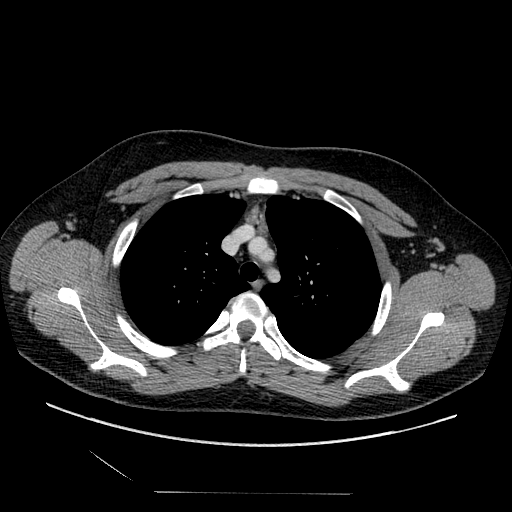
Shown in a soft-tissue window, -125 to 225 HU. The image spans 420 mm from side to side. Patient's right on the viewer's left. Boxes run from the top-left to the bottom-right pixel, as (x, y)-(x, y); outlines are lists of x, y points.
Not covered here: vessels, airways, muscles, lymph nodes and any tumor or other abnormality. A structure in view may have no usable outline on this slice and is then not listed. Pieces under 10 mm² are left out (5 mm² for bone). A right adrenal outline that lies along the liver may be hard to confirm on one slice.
Axial CT image, 15-year-old boy, with intravenous and oral contrast.
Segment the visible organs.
- Spinal canal: (236, 320)-(255, 337)
- Right lung: outline (205, 194) (221, 194) (244, 204) (219, 247) (235, 261) (238, 274) (250, 262) (257, 267) (257, 276) (247, 282) (249, 286) (244, 291) (228, 299) (216, 319) (198, 337) (183, 343) (160, 343) (136, 324) (124, 304) (120, 283) (122, 261) (134, 239) (161, 208) (181, 198); 93.3 cm²
- Left lung: outline (275, 196) (326, 202) (350, 216) (369, 243) (379, 276) (377, 308) (369, 326) (338, 353) (326, 357) (301, 353) (282, 334) (276, 315) (262, 298) (265, 286) (277, 284) (282, 279) (278, 248) (266, 220) (268, 201); 94.5 cm²
- Thymus: outline (258, 199) (260, 199) (262, 203) (263, 215) (266, 226) (265, 231) (257, 223) (253, 221) (243, 220) (248, 214) (255, 201); 2.6 cm²
- Esophagus: (251, 280)-(264, 291)
- Bones: outline (62, 287) (70, 288) (75, 291) (79, 298) (81, 310) (85, 317) (85, 321) (80, 311) (74, 305) (62, 302) (58, 298) (58, 291); (90, 330)-(95, 336); outline (98, 340) (110, 351) (139, 362) (145, 369) (145, 375) (142, 375) (127, 365) (119, 363) (111, 364) (104, 368) (93, 368) (91, 365) (99, 360) (104, 351); outline (133, 222) (135, 222) (135, 230) (133, 232) (133, 235) (119, 261) (114, 263) (114, 250) (118, 239) (123, 230); outline (119, 316) (138, 334) (156, 345) (171, 349) (174, 353) (168, 356) (159, 357) (149, 354) (140, 349) (122, 331) (118, 322); outline (197, 184) (200, 185) (202, 190) (201, 192) (184, 195) (180, 197) (175, 196) (176, 193) (183, 188) (189, 186) (191, 187); outline (245, 294) (253, 294) (262, 301) (266, 309) (261, 318) (263, 323) (270, 316) (273, 317) (280, 334) (292, 348) (303, 356) (329, 367) (324, 371) (308, 369) (281, 354) (276, 359) (258, 340) (251, 339) (256, 326) (249, 319) (238, 322) (236, 331) (239, 340) (237, 343) (226, 342) (206, 349) (204, 347) (205, 340) (225, 331) (230, 323) (227, 322) (214, 331) (207, 331) (222, 312) (226, 311) (231, 314) (233, 305) with a hole (263, 329) (273, 337) (277, 342) (276, 345) (265, 336); (240, 350)-(245, 371); (248, 178)-(277, 192); outline (328, 190) (336, 194) (349, 206) (353, 207) (356, 210) (359, 219) (358, 220) (340, 206) (326, 200) (323, 194); outline (430, 312) (442, 313) (444, 316) (442, 323) (437, 326) (428, 326) (425, 328) (418, 336) (413, 345) (398, 360) (395, 366) (398, 376) (407, 383) (407, 388) (397, 389) (383, 375) (365, 376) (356, 380) (349, 386) (346, 386) (346, 382) (354, 374) (381, 367) (395, 359) (403, 352) (417, 335) (423, 317); outline (386, 284) (389, 284) (391, 289) (391, 300) (389, 310) (385, 321) (379, 331) (377, 333) (373, 333) (374, 323) (378, 313) (382, 291)
- Skin surface: outline (172, 129) (209, 132) (264, 146) (329, 146) (364, 150) (391, 158) (420, 175) (455, 208) (486, 231) (510, 259) (509, 295) (497, 338) (481, 374) (454, 394) (405, 415) (331, 423) (251, 413) (173, 413) (136, 409) (85, 395) (30, 363) (18, 348) (2, 295) (1, 234) (38, 196) (115, 144) (145, 132)